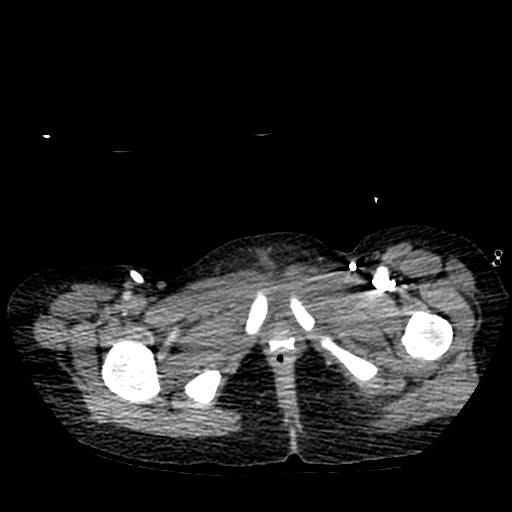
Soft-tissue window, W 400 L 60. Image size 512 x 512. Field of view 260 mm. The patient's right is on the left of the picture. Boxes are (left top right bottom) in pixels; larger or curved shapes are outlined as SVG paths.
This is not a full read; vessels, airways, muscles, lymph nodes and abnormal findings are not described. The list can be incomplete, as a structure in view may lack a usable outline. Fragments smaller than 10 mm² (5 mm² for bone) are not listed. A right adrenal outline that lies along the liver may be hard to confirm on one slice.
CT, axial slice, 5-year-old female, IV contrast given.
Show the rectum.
At (272 347 293 367).
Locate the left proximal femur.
At (402 311 452 360).
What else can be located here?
- Uterus and cervix: (267 335 293 346)
- Right proximal femur: outline M117 342H130L150 351L159 385V391L153 397L145 401H132L112 391L104 381L101 371L108 353Z
- Other bones: (185 370 220 403); (246 294 267 333); outline M293 299L300 302L303 308L313 319V326L311 329L306 330L296 319L291 307Z; outline M326 337L329 338L331 342L337 347L372 364L376 368V372L366 380H361L357 378L330 349L322 345V341Z
- Skin surface: outline M396 226H429L472 242L491 259L507 294L497 338L473 390L451 420L424 447L402 457L348 465L283 461L257 467H220L210 464L162 465L106 453L81 441L46 402L20 354L10 324L8 304L13 292L28 277L49 268L123 264L153 271L176 270L227 242L254 234L296 232L333 248L345 249L379 230Z